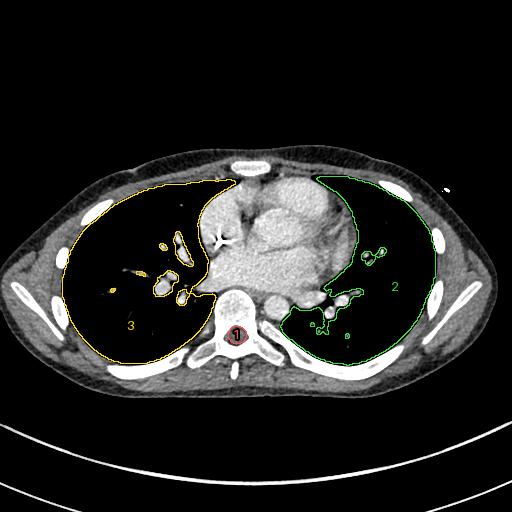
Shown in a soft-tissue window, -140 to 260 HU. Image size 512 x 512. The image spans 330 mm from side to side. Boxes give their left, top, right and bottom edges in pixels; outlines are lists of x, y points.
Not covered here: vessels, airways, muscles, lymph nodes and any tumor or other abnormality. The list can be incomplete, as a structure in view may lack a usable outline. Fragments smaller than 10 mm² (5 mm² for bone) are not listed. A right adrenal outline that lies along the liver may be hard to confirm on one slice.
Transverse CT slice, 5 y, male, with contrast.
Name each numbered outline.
1: spinal canal
2: left lung
3: right lung
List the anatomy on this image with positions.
- Right lung: outline (226, 179) (234, 180) (235, 184) (204, 206) (197, 224) (199, 241) (208, 263) (205, 276) (190, 292) (196, 296) (212, 293) (216, 297) (200, 330) (168, 355) (147, 363) (120, 363) (94, 350) (74, 327) (62, 297) (62, 277) (68, 255) (82, 231) (114, 204) (148, 188) with a hole (177, 231) (193, 262) (191, 266) (184, 264) (175, 253) (173, 239) with a hole (168, 270) (175, 273) (178, 280) (170, 292) (156, 296) (153, 287) (157, 278) with a hole (183, 289) (189, 295) (180, 305) (176, 298); 84.5 cm²
- Heart: outline (275, 177) (298, 177) (316, 182) (344, 203) (353, 221) (355, 242) (347, 262) (326, 281) (306, 291) (282, 293) (245, 285) (216, 264) (202, 239) (201, 217) (213, 199) (247, 182); 58.9 cm²
- Spinal canal: left=228, top=326, right=246, bottom=344
- Esophagus: left=253, top=291, right=267, bottom=300
- Left lung: outline (319, 176) (348, 176) (374, 184) (404, 200) (428, 228) (435, 250) (435, 277) (417, 320) (385, 351) (349, 365) (315, 357) (289, 339) (280, 327) (293, 306) (300, 310) (319, 307) (323, 312) (324, 326) (318, 327) (316, 332) (327, 334) (328, 321) (336, 317) (337, 310) (348, 305) (353, 296) (363, 293) (357, 288) (330, 296) (331, 290) (323, 288) (351, 263) (358, 231) (345, 201) (318, 181) (316, 178) with a hole (365, 251) (375, 256) (369, 265) (361, 258); 64.0 cm²
- Bones: outline (13, 282) (18, 283) (26, 289) (42, 309) (46, 317) (62, 335) (62, 339) (59, 339) (46, 322) (21, 300) (12, 288) (11, 284); left=51, top=296, right=68, bottom=329; left=55, top=247, right=68, bottom=268; outline (109, 199) (112, 202) (106, 209) (88, 223) (83, 225) (81, 223) (82, 218) (90, 209) (100, 202); outline (181, 349) (187, 350) (183, 354) (181, 361) (175, 366) (157, 374) (146, 376) (143, 378) (123, 379) (115, 376) (108, 370) (108, 366) (114, 365) (139, 366) (157, 362); outline (230, 290) (241, 290) (250, 297) (255, 309) (254, 319) (257, 334) (283, 356) (279, 365) (268, 361) (255, 352) (235, 358) (217, 354) (198, 367) (191, 368) (188, 365) (187, 362) (191, 355) (214, 336) (216, 303) (224, 293) with a hole (234, 324) (241, 326) (249, 336) (238, 346) (230, 345) (223, 339) (225, 333); left=230, top=362, right=238, bottom=378; left=232, top=161, right=269, bottom=176; outline (264, 321) (269, 323) (310, 356) (337, 366) (349, 367) (360, 365) (397, 346) (403, 346) (403, 348) (392, 362) (369, 377) (357, 380) (334, 378) (294, 364) (287, 350) (262, 330) (260, 324); outline (380, 181) (391, 182) (403, 188) (411, 196) (411, 200) (406, 200) (389, 191) (379, 183); outline (474, 282) (479, 282) (481, 284) (479, 288) (462, 306) (458, 308) (445, 321) (427, 343) (423, 343) (423, 339) (442, 320) (460, 294); left=427, top=281, right=443, bottom=318; left=432, top=228, right=445, bottom=253
- Skin surface: outline (304, 144) (353, 150) (413, 172) (444, 199) (489, 256) (497, 279) (491, 314) (475, 340) (433, 372) (392, 391) (358, 398) (305, 395) (122, 397) (94, 391) (58, 373) (34, 356) (1, 318) (1, 262) (94, 182) (151, 160) (190, 150)